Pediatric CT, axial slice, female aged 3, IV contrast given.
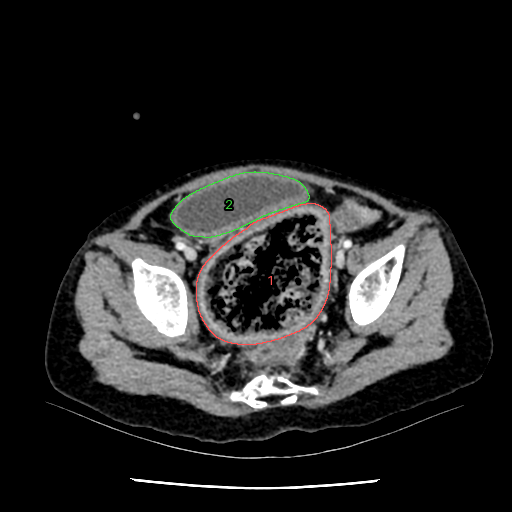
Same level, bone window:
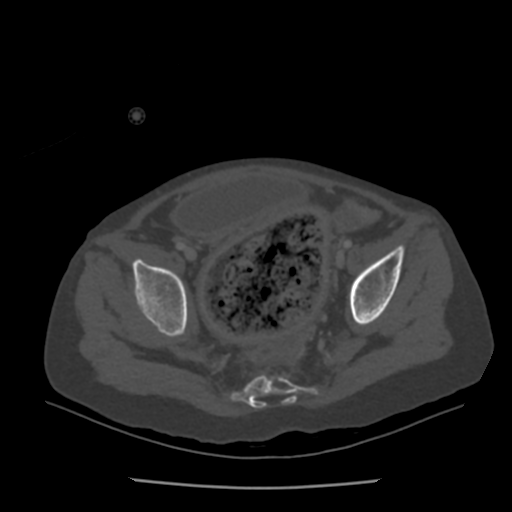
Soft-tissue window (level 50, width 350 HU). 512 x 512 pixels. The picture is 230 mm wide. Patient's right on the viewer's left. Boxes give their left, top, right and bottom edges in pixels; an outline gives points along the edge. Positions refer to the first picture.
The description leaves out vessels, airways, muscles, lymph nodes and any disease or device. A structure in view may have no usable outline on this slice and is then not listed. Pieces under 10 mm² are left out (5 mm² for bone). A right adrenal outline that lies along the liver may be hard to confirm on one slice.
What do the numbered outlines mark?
1: rectum
2: urinary bladder
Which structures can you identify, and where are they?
- Urinary bladder: outline (254, 171) (279, 174) (299, 181) (307, 190) (308, 200) (211, 237) (189, 235) (170, 219) (175, 206) (189, 194) (229, 176)
- Rectum: outline (306, 203) (325, 208) (330, 224) (329, 290) (317, 317) (299, 331) (262, 343) (237, 344) (216, 337) (202, 320) (196, 301) (196, 281) (202, 266) (222, 245) (253, 222)
- Large intestine: outline (346, 197) (355, 199) (362, 206) (381, 210) (382, 214) (380, 218) (375, 223) (368, 226) (364, 226) (362, 224) (361, 218) (344, 205) (343, 199)
- Bones: outline (137, 258) (149, 265) (166, 268) (181, 280) (186, 291) (188, 312) (183, 333) (168, 336) (160, 332) (143, 314) (134, 294) (132, 262); outline (275, 373) (288, 374) (293, 384) (304, 388) (314, 388) (317, 393) (298, 390) (296, 392) (290, 393) (270, 392) (262, 395) (259, 394) (254, 399) (258, 402) (265, 402) (266, 404) (262, 407) (255, 408) (244, 401) (233, 400) (230, 397) (234, 392) (242, 393) (246, 385) (256, 377) (261, 375) (268, 376); left=282, top=396, right=295, bottom=403; outline (399, 245) (404, 247) (404, 253) (399, 279) (389, 303) (373, 321) (364, 325) (358, 324) (354, 321) (349, 307) (349, 292) (353, 281) (362, 270)
- Skin surface: outline (258, 158) (296, 160) (329, 168) (419, 201) (441, 216) (474, 276) (489, 322) (490, 352) (483, 369) (472, 382) (442, 398) (367, 425) (291, 432) (259, 441) (218, 444) (118, 423) (68, 399) (56, 389) (45, 364) (50, 315) (64, 274) (92, 230) (115, 211) (178, 176) (213, 164)